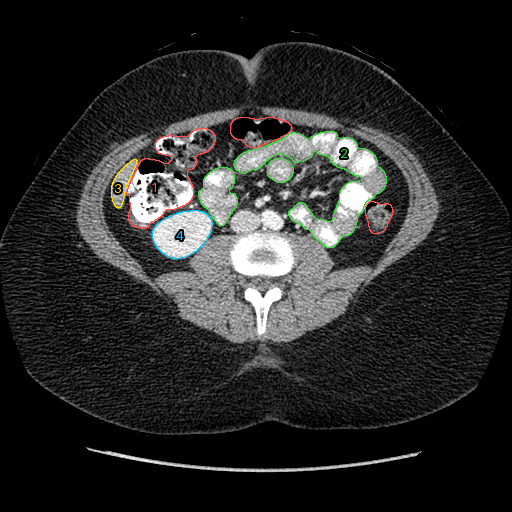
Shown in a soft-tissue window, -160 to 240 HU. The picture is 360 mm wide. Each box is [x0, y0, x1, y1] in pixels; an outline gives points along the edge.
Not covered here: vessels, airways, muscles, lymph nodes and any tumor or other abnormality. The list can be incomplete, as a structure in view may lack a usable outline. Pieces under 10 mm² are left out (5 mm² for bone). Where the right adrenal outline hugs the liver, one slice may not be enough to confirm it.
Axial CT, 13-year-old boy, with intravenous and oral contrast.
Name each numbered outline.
1: large intestine
2: small intestine
3: liver
4: right kidney
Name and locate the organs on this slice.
Liver: outline 133,159 136,159 137,161 126,185 122,204 118,208 114,205 112,201 111,185 117,173
Large intestine: outline 198,128 211,130 215,141 208,151 195,157 195,166 187,171 193,187 191,200 175,209 167,209 146,228 132,225 128,220 130,203 126,191 140,160 149,158 167,163 171,157 157,152 156,140 168,135 187,136; [230, 117, 292, 147]; [365, 201, 392, 233]
Right kidney: [152, 210, 212, 258]
Small intestine: [198, 167, 237, 225]; outline 324,131 334,131 339,138 352,138 359,148 372,152 386,176 384,188 365,203 353,231 344,235 333,247 324,246 308,229 293,221 288,211 302,202 316,218 330,221 341,188 348,182 360,180 359,176 337,167 327,156 315,151 311,157 298,162 279,153 257,169 245,173 239,172 233,165 241,153 275,142 292,132 309,138; [266, 158, 293, 182]
Bones: [231, 233, 293, 275]; outline 249,287 259,292 263,298 269,290 275,287 277,287 281,292 281,296 279,299 273,301 269,306 266,316 265,330 262,333 258,332 255,308 252,303 244,297 244,293
Skin surface: outline 288,41 319,42 340,48 385,70 445,127 503,202 510,217 510,294 493,349 476,384 464,399 439,413 398,427 373,431 303,429 266,421 220,435 158,437 114,427 59,401 28,371 1,294 1,231 25,191 92,101 131,70 169,52 221,50 251,54 265,46